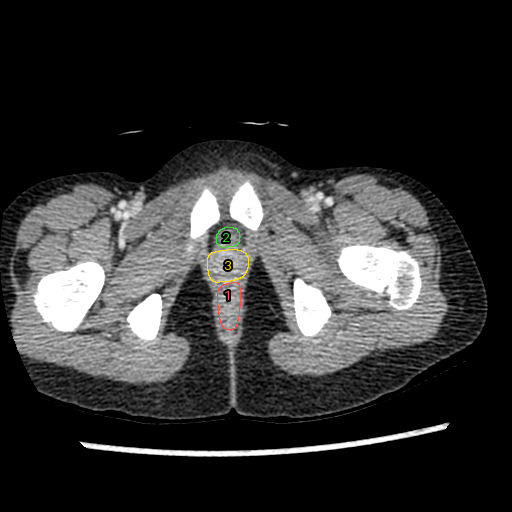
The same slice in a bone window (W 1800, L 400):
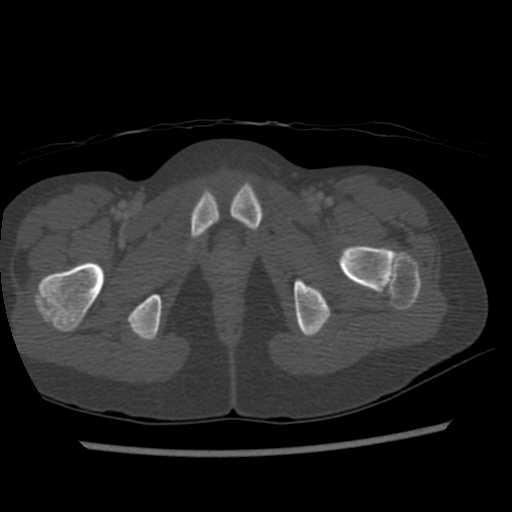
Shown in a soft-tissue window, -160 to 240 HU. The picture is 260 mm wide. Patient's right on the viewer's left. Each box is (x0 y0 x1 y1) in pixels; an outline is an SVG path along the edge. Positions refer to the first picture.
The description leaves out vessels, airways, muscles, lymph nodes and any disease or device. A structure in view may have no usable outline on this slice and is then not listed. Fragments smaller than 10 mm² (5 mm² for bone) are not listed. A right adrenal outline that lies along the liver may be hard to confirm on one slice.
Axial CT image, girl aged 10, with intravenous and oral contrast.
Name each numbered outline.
1: rectum
2: urinary bladder
3: uterus and cervix
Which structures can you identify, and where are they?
| Label | Position |
|---|---|
| Urinary bladder | (216 227 240 247) |
| Rectum | (217 282 240 330) |
| Uterus and cervix | (207 249 248 282) |
| Right proximal femur | outline M87 262L98 264L102 268L103 284L78 324L71 331L61 330L46 321L38 311L35 304L38 285L49 274L67 271Z |
| Left proximal femur | outline M354 245L387 248L394 252L408 254L416 261L421 287L409 307L395 308L386 288L379 292L352 281L344 274L339 265V256L346 247Z |
| Other bones | (128 294 161 340); (190 190 219 237); (230 183 262 229); (294 280 330 335) |
| Outer skin contour | outline M214 139L255 142L307 168L379 167L400 172L423 184L442 202L456 222L481 275L486 315L477 337L462 351L403 387L353 411L317 419L251 418L230 414L201 420H166L114 412H90L48 398L37 387L22 359L1 300V215L22 192L43 180L85 172H106L140 179L152 174L185 148Z |